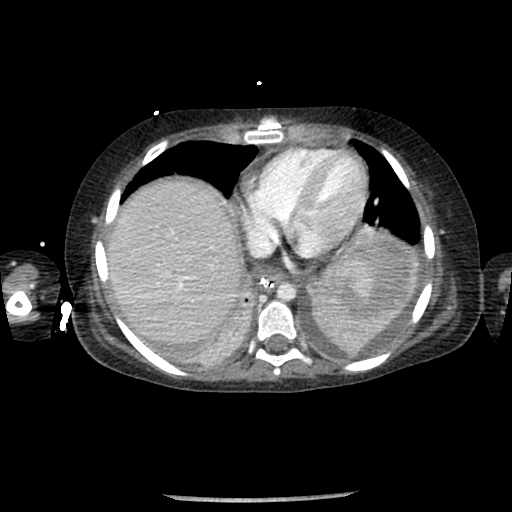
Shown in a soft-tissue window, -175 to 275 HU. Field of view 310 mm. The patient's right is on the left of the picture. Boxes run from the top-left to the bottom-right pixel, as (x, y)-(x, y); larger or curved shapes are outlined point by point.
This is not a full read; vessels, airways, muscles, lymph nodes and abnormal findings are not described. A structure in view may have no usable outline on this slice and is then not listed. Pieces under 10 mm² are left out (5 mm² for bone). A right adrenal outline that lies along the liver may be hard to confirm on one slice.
CT, axial slice, girl aged 8, IV contrast given.
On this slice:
Spinal canal: (265, 333)-(287, 351)
Right lung: outline (190, 141) (254, 146) (257, 150) (254, 157) (239, 172) (228, 195) (201, 177) (175, 171) (151, 179) (127, 192) (128, 185) (141, 169) (170, 148); 13.7 cm²
Left lung: outline (354, 140) (375, 149) (386, 160) (411, 197) (419, 219) (419, 237) (414, 243) (406, 241) (380, 225) (377, 219) (371, 224) (364, 219) (364, 211) (370, 196) (370, 176) (365, 160) (354, 147); 12.1 cm²
Heart: outline (300, 144) (348, 144) (360, 154) (369, 174) (361, 217) (348, 238) (327, 255) (301, 260) (285, 249) (278, 249) (267, 259) (253, 261) (245, 248) (236, 210) (238, 179) (250, 164) (265, 154) (280, 147); 47.4 cm²
Esophagus: (256, 273)-(278, 293); 1.4 cm²
Liver: outline (165, 180) (196, 184) (213, 193) (224, 204) (233, 224) (239, 258) (240, 284) (229, 315) (208, 337) (183, 344) (155, 343) (127, 324) (116, 303) (107, 267) (108, 246) (124, 206) (146, 186); (331, 254)-(387, 302); 71.1 cm²
Bones: (7, 290)-(31, 316); (95, 242)-(107, 281); (106, 190)-(119, 223); outline (117, 319) (119, 319) (143, 344) (155, 354) (157, 354) (168, 363) (183, 372) (184, 375) (167, 372) (152, 363) (140, 353) (126, 337); (143, 142)-(166, 163); (244, 129)-(282, 143); outline (293, 348) (296, 349) (305, 358) (308, 358) (309, 362) (304, 361) (301, 358) (292, 358) (286, 360) (278, 366) (275, 366) (268, 361) (256, 357) (256, 353) (260, 349) (262, 349) (269, 355) (279, 356) (286, 354); (258, 301)-(296, 340); (274, 369)-(279, 373); outline (383, 354) (388, 355) (381, 363) (376, 366) (365, 370) (346, 369) (346, 366) (354, 362) (380, 356); outline (383, 150) (390, 154) (400, 165) (406, 175) (409, 184) (408, 186) (406, 186) (402, 182) (384, 155); outline (428, 284) (431, 285) (431, 291) (428, 302) (422, 314) (415, 322) (413, 321) (414, 308) (422, 291); (424, 226)-(434, 258)
Skin surface: outline (301, 106) (350, 106) (384, 114) (415, 131) (441, 156) (469, 204) (483, 254) (494, 256) (510, 252) (510, 298) (496, 329) (480, 328) (449, 353) (374, 379) (291, 393) (217, 393) (175, 389) (106, 367) (91, 356) (65, 327) (59, 327) (37, 340) (16, 336) (1, 299) (1, 254) (36, 250) (57, 260) (64, 249) (70, 210) (82, 180) (101, 153) (121, 134) (162, 112) (194, 108)